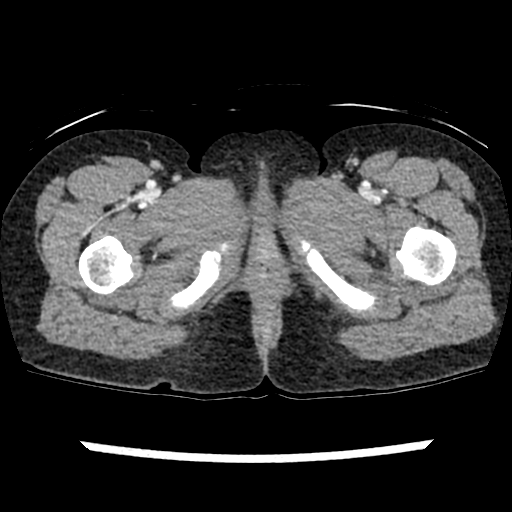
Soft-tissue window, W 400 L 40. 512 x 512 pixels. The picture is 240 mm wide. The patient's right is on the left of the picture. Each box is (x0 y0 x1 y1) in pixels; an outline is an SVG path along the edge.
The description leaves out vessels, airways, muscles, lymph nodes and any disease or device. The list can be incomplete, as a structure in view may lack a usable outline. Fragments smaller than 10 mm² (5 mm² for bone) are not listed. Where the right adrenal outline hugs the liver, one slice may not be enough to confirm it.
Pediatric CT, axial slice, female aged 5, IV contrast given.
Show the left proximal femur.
Outline M411 227L438 232L454 245L456 252L455 263L450 274L443 281L429 284L413 277L404 270L396 256V252L402 247L405 232Z.
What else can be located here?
Right proximal femur: outline M106 236L114 237L131 256L129 268L133 276L111 292L104 294L91 289L84 282L79 272L78 259L86 247Z
Other bones: outline M206 252H216L219 255L218 274L216 279L197 299L189 305L185 307L175 305L172 302L173 296L185 289L194 281L200 270V261L202 256Z; outline M304 243L308 244L312 249L317 251L327 265L345 282L369 294L373 298L372 303L364 309H356L342 301L310 266L307 259V253L302 246Z
Outer skin contour: outline M388 121L430 126L469 145L493 170L510 210V301L491 353L475 372L434 385L388 393L300 394L271 386L223 394H196L171 389L134 392L59 379L38 370L22 355L1 301V213L29 171L60 142L92 130L138 129L167 136L196 154L219 138L235 132L288 130L318 141L347 128Z